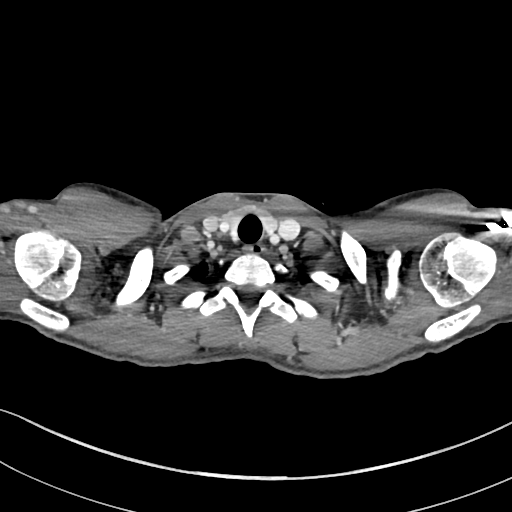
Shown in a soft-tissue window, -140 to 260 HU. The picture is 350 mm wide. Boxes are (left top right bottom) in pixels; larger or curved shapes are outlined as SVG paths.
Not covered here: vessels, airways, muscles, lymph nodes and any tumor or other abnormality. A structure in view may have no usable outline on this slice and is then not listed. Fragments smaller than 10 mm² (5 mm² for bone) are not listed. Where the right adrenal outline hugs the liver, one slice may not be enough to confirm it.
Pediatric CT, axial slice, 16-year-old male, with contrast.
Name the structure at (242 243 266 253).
Esophagus.
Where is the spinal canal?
At (238 285 260 302).
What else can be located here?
- Bones: outline M33 231L46 232L56 240H64L79 252L80 268L77 279L72 291L64 299L41 297L32 290L16 268L14 260L16 241L20 236Z; outline M24 299L31 300L53 312L64 316L68 321L67 327L63 329H56L40 323L22 310L20 305Z; outline M144 249H149L151 251L152 256V269L149 283L143 293L137 299L128 304L118 305L116 302L117 297L126 284L134 258L138 252Z; outline M178 265H185L188 268V270L173 283H167L164 279V275Z; outline M225 286L229 287L235 294L238 300V305L247 316H250L256 310L266 291L271 290L293 309L296 314V318L292 322H289L280 315L274 313L270 309L274 304L272 302L269 305L263 306L259 310L253 323L252 334L251 336H248L244 331L242 321L237 310L225 297L222 298L225 304L224 307L207 316L200 311L199 306L185 307L182 304L190 294L198 291L203 292L204 294L201 302L204 303L214 298Z; (225 255 273 286); (276 264 286 271); outline M291 297L302 300L309 304L315 310L316 314L313 317H307L302 313L298 312Z; outline M318 271H322L338 281V285L335 290H327L312 278L311 275Z; (341 232 366 283); outline M396 250L400 253V261L396 274L397 287L394 296L388 299L385 295V291L388 287L389 281L388 261Z; outline M445 232L476 240L488 246L496 258L492 276L470 300L446 307L437 303L424 285L418 270L420 257L430 241Z; outline M475 305H478L480 307L479 312L466 325L455 333L438 340H429L425 336L426 330L433 323L459 313Z
- Skin surface: outline M84 182L101 184L135 196L163 214H172L198 200L224 192L286 194L325 212L344 214L399 194L428 188L451 190L478 206L510 208L511 322L378 373L337 379L288 373L251 359L150 367L100 357L51 339L23 323L0 318L1 202L48 198L72 184Z